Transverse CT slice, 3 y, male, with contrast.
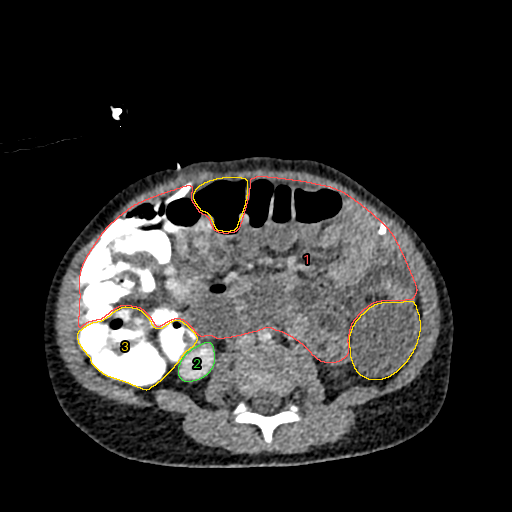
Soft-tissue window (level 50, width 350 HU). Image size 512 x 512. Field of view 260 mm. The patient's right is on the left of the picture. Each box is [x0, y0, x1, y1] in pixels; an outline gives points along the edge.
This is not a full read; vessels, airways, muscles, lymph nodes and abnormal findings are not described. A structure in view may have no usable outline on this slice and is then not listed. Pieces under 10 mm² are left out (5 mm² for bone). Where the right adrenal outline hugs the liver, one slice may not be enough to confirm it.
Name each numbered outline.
1: small bowel
2: right kidney
3: large bowel
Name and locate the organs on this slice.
[{"structure": "large bowel", "location": ["outline 125,306 141,310 156,328 180,320 197,337 194,345 174,367 146,390 103,374 91,363 78,343 79,330", "[193, 177, 247, 231]", "outline 403,301 413,301 419,314 420,331 413,352 407,361 388,377 368,379 360,375 350,357 349,335 352,326 360,315 374,304"]},
{"structure": "small bowel", "location": ["outline 256,176 330,186 360,203 394,236 416,285 414,297 377,301 365,308 351,324 347,355 336,362 320,361 297,340 270,327 224,338 200,336 179,318 156,326 142,309 130,305 121,305 101,319 78,326 82,264 101,233 119,215 145,199 190,185 192,201 209,218 213,228 219,232 233,232 242,220 250,179"]},
{"structure": "right kidney", "location": ["[178, 342, 214, 381]"]},
{"structure": "bone", "location": ["outline 240,404 243,404 247,412 255,413 264,417 270,417 285,411 290,411 293,406 296,408 294,413 297,415 298,419 295,421 278,424 273,429 271,433 271,440 268,442 265,440 262,429 257,424 236,421 238,414 235,413 235,411"]},
{"structure": "body surface (skin)", "location": ["outline 251,156 306,159 326,164 381,199 418,234 443,276 452,310 453,342 443,403 431,422 411,438 386,449 344,459 294,466 189,468 146,463 118,455 77,427 54,393 44,355 43,318 56,269 69,246 96,213 134,181 159,170 193,162"]}]